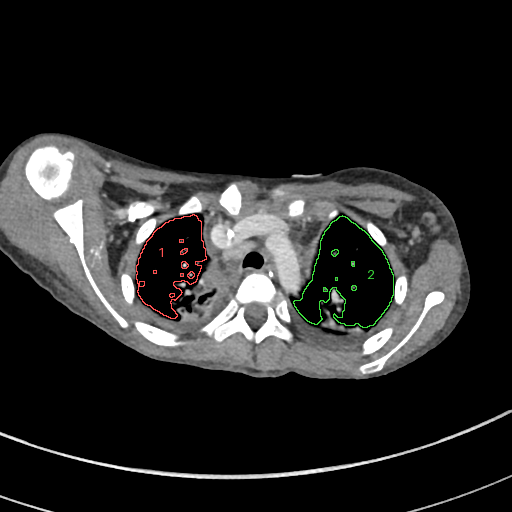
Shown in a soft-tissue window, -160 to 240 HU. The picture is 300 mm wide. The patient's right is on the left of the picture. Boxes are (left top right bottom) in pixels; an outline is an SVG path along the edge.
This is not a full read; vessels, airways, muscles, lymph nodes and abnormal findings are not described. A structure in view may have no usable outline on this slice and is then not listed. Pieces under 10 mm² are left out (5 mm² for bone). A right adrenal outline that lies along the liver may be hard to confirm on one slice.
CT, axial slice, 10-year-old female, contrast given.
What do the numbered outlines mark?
1: right lung
2: left lung
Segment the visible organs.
[{"structure": "vertebral canal", "location": ["(245 305 266 328)"]},
{"structure": "right lung", "location": ["outline M192 214L201 221V239L206 259L195 262L201 265L195 282L189 284L182 280L173 283L182 292L170 302L177 314L175 318H170L145 304L138 295L136 265L146 241L157 228L174 218Z"]},
{"structure": "left lung", "location": ["outline M342 215L364 230L382 250L393 274L391 301L375 323L367 327L357 323L345 325L333 317L334 313L342 316L345 302L335 287L330 290L326 302H319L322 319L317 324L307 321L293 303L302 297L312 279L324 231Z"]},
{"structure": "esophagus", "location": ["(246 268 255 274)", "(258 264 274 278)"]},
{"structure": "bone", "location": ["(26 147 73 199)", "outline M79 200H81L82 202L83 259L85 265L104 299L112 309L126 322L127 325L124 327L114 317L96 293L86 275L84 266L75 245L69 240L70 237L54 216V214L58 210L74 204Z", "(121 274 133 303)", "(136 219 155 243)", "outline M137 322L153 326L172 334L175 337L173 340L177 343L175 345H160L154 343L145 337L137 329Z", "(180 197 201 213)", "outline M232 300L235 301L237 307L232 315L224 322L227 323L231 321L237 315L238 311L241 308H243V318L249 327L252 336L249 339L242 332L236 331L219 341L215 338L213 332L210 334L204 330V328Z", "(220 185 241 214)", "(236 274 275 302)", "outline M268 307H270L273 310L275 318L289 333L288 339L281 338L275 335H268L259 342L255 340L256 333L268 318Z", "(276 300 289 321)", "(289 200 303 215)", "(330 212 335 215)", "outline M434 291L441 292L444 295V298L439 303L433 305L426 312L415 331L401 346L387 358L382 367L378 371L375 373L368 374L363 372L360 369L363 365L371 363L388 354L411 331L423 311L426 297L431 292Z", "outline M388 328L391 329V334L384 344L371 353H364V343L372 336Z", "(367 224 385 245)", "(395 277 406 303)"]},
{"structure": "body surface (skin)", "location": ["outline M42 133L76 136L147 162L197 172L277 178L328 176L346 168L370 167L402 176L435 195L453 218L469 272V298L465 310L451 332L436 346L412 362L376 377L327 379L298 374L258 377L148 357L68 309L1 254V159L23 141Z"]}]